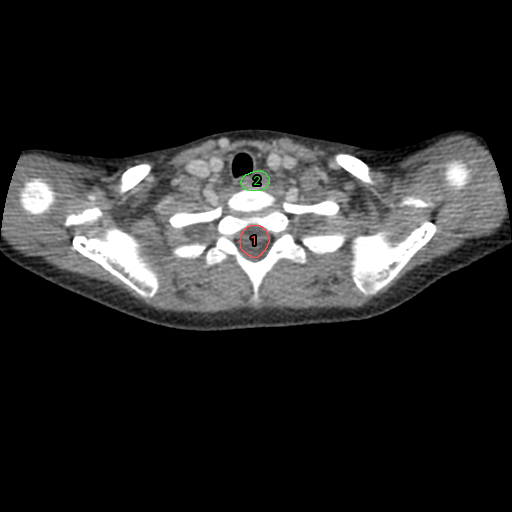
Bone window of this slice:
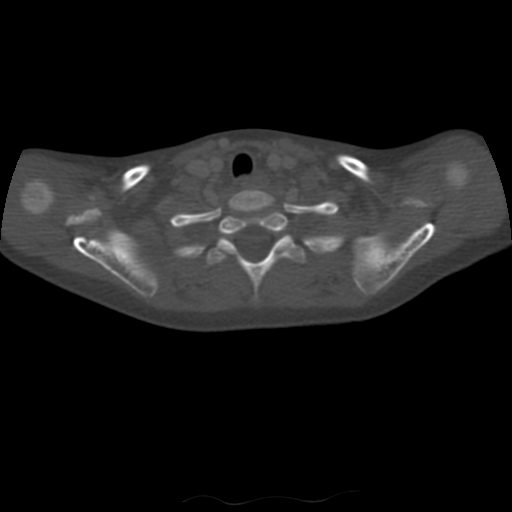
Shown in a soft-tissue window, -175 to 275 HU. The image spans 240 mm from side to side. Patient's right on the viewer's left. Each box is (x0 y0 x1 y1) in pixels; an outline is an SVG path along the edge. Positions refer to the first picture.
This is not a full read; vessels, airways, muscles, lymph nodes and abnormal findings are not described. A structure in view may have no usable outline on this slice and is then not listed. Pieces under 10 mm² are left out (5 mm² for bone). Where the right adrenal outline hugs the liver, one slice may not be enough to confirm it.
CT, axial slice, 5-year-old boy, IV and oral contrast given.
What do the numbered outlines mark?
1: spinal canal
2: esophagus
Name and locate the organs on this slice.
[{"structure": "spinal canal", "location": ["(239 225 269 257)"]},
{"structure": "esophagus", "location": ["(240 170 269 190)"]},
{"structure": "skeleton", "location": ["(22 180 53 213)", "(66 207 101 225)", "outline M112 229L128 235L137 244V255L157 280V288L151 296L141 295L99 263L73 248V239L77 235L88 240L90 238L103 240L107 232Z", "outline M143 164L149 166V171L147 174L133 187L125 191H122L121 186L123 174L128 169Z", "outline M218 207L221 208L220 215L209 221L191 223L179 228L174 227L169 221L170 218L177 213H201L214 210Z", "(175 244 204 257)", "outline M275 211L283 214L288 220L285 228L281 231L274 232L251 222L226 237L243 258L251 262H258L268 254L278 239L288 234L293 242L303 250L305 255L303 262L280 257L262 277L256 291L250 277L238 263L234 254L226 253L225 257L218 262L210 264L207 262L206 256L208 252L216 247L218 239L224 235L219 231L218 226L226 216L239 219L262 218Z", "(228 190 273 211)", "outline M328 200H331L338 206V210L332 216L318 214L313 211L293 213L290 211H286L283 206L285 202L289 204L312 206Z", "(303 234 343 253)", "outline M340 154L352 156L364 163L368 168V175L370 181L365 182L341 166L336 160V157Z", "outline M424 222H430L436 227L428 241L375 293L368 294L362 291L356 285L353 274L355 240L360 236H374L382 232L384 239L394 248Z", "(404 198 427 207)", "(447 164 467 186)"]},
{"structure": "outer skin contour", "location": ["outline M236 130H272L376 149L404 146L449 131L469 132L484 144L497 172L510 209V244L373 317L327 324L218 331L179 329L133 317L64 289L1 255V208L15 170L27 153L51 150L93 156H126Z"]}]